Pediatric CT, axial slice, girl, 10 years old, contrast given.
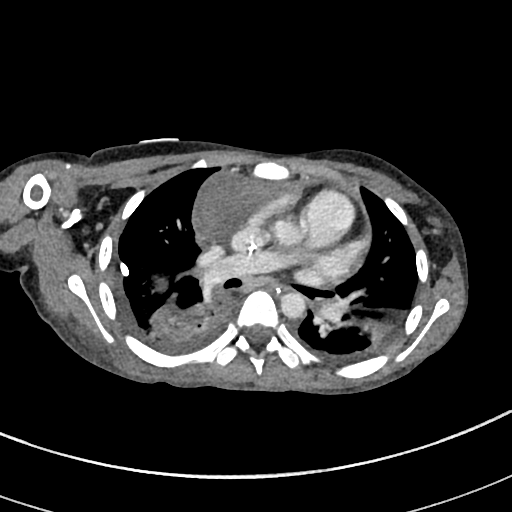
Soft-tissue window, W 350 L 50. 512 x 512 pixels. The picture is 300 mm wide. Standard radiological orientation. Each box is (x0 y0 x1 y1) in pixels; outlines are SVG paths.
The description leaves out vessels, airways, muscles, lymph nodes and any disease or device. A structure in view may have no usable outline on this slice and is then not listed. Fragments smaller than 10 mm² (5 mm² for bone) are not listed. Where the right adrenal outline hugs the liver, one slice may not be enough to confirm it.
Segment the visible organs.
Right lung at outline M198 168H210L212 171L196 189L189 213L193 231L191 240L198 250L195 258L188 267L173 274L151 265L143 280L129 293L125 279L130 275V270L120 257L119 246L130 217L157 188L183 172Z with a hole M177 215L188 228L185 236L175 225Z; (133 302 140 314); (147 296 162 307). The spinal canal is at (247 324 268 344). Heart at outline M314 184L332 185L347 192L359 203L369 223L367 253L356 272L341 282L327 283L297 277L274 267L260 254L248 233V219L261 205L288 191Z. Esophagus at (268 283 287 297). The left lung is at outline M308 317L311 320V324L316 328L319 338L322 340L326 339L332 333L337 332L342 335L352 329L358 336L364 338L367 343L361 349H354L346 352L329 351L325 347H314L299 333L302 323Z; outline M363 190L376 196L397 219L413 249L417 279L409 304L405 307L368 305L372 293L367 285L345 289L366 263L374 241V227L362 196Z with a hole M385 255H390V259L385 264L379 265V261Z. Bones at (23 173 50 209); outline M73 275H77L82 281L89 302L102 327L113 339L112 341L110 342L104 337L87 304L69 288L68 279Z; (99 237 112 269); (99 283 115 318); (122 192 143 218); outline M230 324L235 328L236 333L224 347L234 349L235 355L223 365L217 361L218 357L216 355L211 361H198L193 359L179 365L169 367L158 366L142 359L130 348L126 341V338L129 336L161 354L167 356H183L199 351L211 344L226 331Z; (194 160 205 166); (236 336 248 350); (238 291 277 326); (250 358 263 373); (254 163 287 179); outline M282 324L288 333L307 352L315 358L314 360L310 359L305 363L298 355L297 364L293 367H290L280 357L279 352L276 349L270 351L266 348L273 337L277 340L282 348H290L285 343L278 332L279 327Z; outline M380 356L386 357V361L381 367L370 374L354 378L347 377L338 373L345 367Z; (386 199 406 223); outline M441 299L447 300L449 305L448 309L439 315L431 323L412 350L403 359L397 360V357L402 352L405 351L422 332L433 313L435 305Z; (406 306 421 333); (416 250 427 281). Skin surface: outline M180 140L214 142L276 153L352 149L377 156L398 168L444 206L461 235L469 288L465 313L455 332L439 349L403 376L370 390L337 395L139 382L102 369L81 357L38 314L18 280L0 269L1 168L44 152L90 153L135 142L174 143Z.